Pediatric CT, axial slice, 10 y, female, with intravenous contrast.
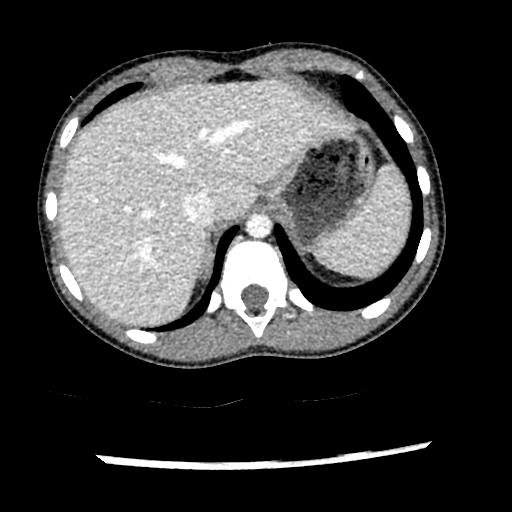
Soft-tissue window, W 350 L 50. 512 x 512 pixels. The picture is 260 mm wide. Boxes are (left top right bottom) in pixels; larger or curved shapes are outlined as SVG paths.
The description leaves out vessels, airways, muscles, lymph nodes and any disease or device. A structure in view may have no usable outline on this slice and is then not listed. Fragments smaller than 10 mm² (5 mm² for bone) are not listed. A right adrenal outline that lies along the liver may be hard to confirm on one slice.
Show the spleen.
Outline M389 163L395 164L400 170L411 199V224L399 255L386 270L370 277L343 274L325 267L315 258L314 251L358 213L370 195L379 169Z; area 16.0 cm².
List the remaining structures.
- Vertebral canal: (242 286 265 307)
- Right lung: outline M130 84L137 85L138 87L102 109L97 111L96 110L97 106L106 97L115 92L119 88Z; outline M233 228H235V231L223 253V258L221 260V266L219 269V275L216 283L210 291L209 300L205 308L192 321L177 327L168 328V325L178 320H181L202 300L214 274V267L216 265V255L218 253V245L222 237L230 229Z; area 3.2 cm²
- Left lung: outline M344 76L358 82L370 94L405 144L421 195V234L409 266L386 293L354 309H329L313 303L290 276L276 238V227L282 230L299 261L315 280L328 288L348 290L381 278L396 263L408 245L414 220L410 183L376 128L346 106L340 84Z; area 15.2 cm²
- Heart: (305 72 341 101); area 1.8 cm²
- Liver: outline M266 80H278L293 86L353 123L355 128L329 133L303 148L286 169L259 192L244 212L224 226L213 218L217 202L212 195L197 191L185 198L183 212L186 220L202 229L206 237L201 265L189 297L181 313L173 320L159 325H135L104 313L79 285L68 261L61 233V188L80 134L97 116L128 100L199 83Z; area 104.1 cm²
- Stomach: outline M334 134H359L366 141L373 158V180L356 213L327 240L312 249H305L264 201L263 194L304 150Z; area 21.3 cm²
- Right adrenal: outline M207 238L211 241L214 250V255L209 277L206 283H204L199 276L205 259Z; area 1.0 cm²
- Bone: (45 192 57 219); (60 118 77 146); (60 265 81 299); (127 329 155 343); (208 292 220 311); outline M245 242L269 245L278 257L287 282L284 297L286 304L274 309L259 337L234 309L227 307L221 287L229 252L236 244Z with a hole M250 283H258L269 292L264 305L267 311L263 316L249 317L243 311L245 306L240 292Z; (290 289 312 311); (356 72 362 77); (362 298 389 318); (395 116 412 142); (416 229 430 261); (418 167 429 193)
- Body surface (skin): outline M277 42L324 44L356 55L384 78L415 116L432 148L443 194L445 237L437 269L421 298L400 321L375 339L337 355L315 358L257 356L208 367L184 368L151 363L125 353L96 336L71 314L57 295L46 268L37 198L42 165L54 129L68 105L84 88L102 74L134 58L170 50L226 51Z